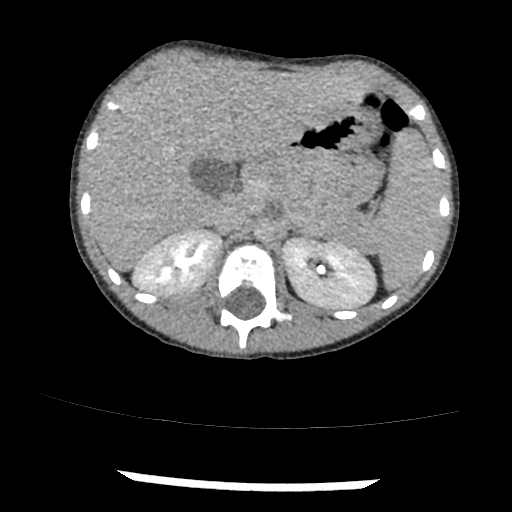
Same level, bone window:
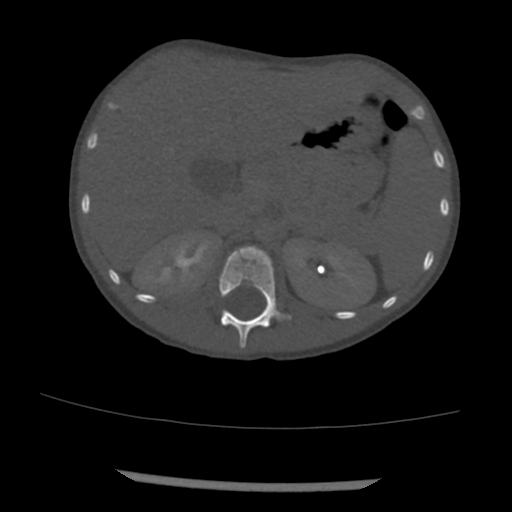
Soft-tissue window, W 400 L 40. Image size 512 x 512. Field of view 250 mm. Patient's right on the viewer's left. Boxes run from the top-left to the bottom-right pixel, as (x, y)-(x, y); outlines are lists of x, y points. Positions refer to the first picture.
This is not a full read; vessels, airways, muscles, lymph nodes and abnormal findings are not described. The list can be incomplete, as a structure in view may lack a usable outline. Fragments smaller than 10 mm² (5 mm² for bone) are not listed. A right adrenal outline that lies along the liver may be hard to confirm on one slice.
Transverse CT slice, 4-year-old male, IV contrast given.
Outlined structures:
| Organ or tissue | Where |
|---|---|
| Spinal canal | (226, 287)-(264, 320) |
| Liver | outline (177, 68) (343, 75) (366, 79) (374, 88) (365, 92) (353, 105) (316, 119) (244, 159) (227, 160) (215, 156) (192, 159) (186, 167) (187, 175) (201, 194) (217, 203) (213, 222) (209, 226) (189, 227) (164, 236) (150, 246) (132, 268) (123, 271) (106, 257) (94, 234) (89, 183) (92, 164) (105, 130) (126, 99) (148, 79) |
| Gallbladder | (189, 158)-(236, 197) |
| Spleen | outline (406, 128) (414, 128) (422, 135) (439, 177) (440, 232) (437, 243) (423, 256) (420, 270) (401, 286) (388, 289) (384, 285) (379, 255) (381, 232) (378, 219) (386, 200) (394, 140) |
| Stomach | outline (345, 109) (360, 109) (370, 112) (378, 124) (378, 139) (367, 145) (344, 150) (305, 151) (270, 160) (261, 158) (266, 150) (286, 138) |
| Pancreas | (234, 194)-(263, 215); (252, 163)-(288, 195); (324, 210)-(379, 253) |
| Duodenum | (221, 192)-(236, 205); (240, 155)-(260, 181) |
| Small intestine | outline (366, 147) (384, 167) (384, 178) (378, 189) (355, 207) (333, 212) (321, 237) (307, 237) (296, 232) (280, 206) (281, 200) (290, 191) (288, 173) (282, 160) (308, 152) (342, 152) |
| Large intestine | outline (378, 91) (392, 96) (410, 119) (409, 125) (398, 130) (393, 135) (390, 145) (390, 156) (387, 160) (383, 160) (378, 157) (371, 147) (381, 138) (380, 123) (378, 119) (371, 110) (359, 108) (357, 106) (367, 93) |
| Right kidney | outline (189, 229) (210, 230) (221, 239) (221, 247) (208, 279) (195, 289) (174, 295) (160, 295) (137, 288) (132, 282) (132, 273) (145, 253) (162, 239) |
| Left kidney | outline (289, 238) (335, 242) (364, 255) (376, 279) (374, 296) (367, 303) (350, 309) (321, 308) (302, 300) (292, 287) (282, 259) (282, 246) |
| Bones | (81, 193)-(90, 214); (86, 132)-(98, 149); (108, 102)-(118, 109); (108, 269)-(120, 284); (135, 293)-(155, 303); outline (244, 246) (255, 246) (264, 251) (270, 258) (273, 268) (276, 309) (281, 314) (291, 317) (280, 320) (272, 317) (267, 327) (260, 325) (252, 327) (247, 333) (245, 346) (240, 347) (237, 329) (231, 324) (221, 324) (222, 310) (228, 311) (238, 319) (248, 320) (259, 315) (266, 306) (263, 294) (253, 285) (251, 280) (243, 279) (226, 295) (220, 294) (219, 277) (226, 260) (233, 251); (335, 311)-(356, 319); (382, 295)-(396, 308); (409, 105)-(424, 119); (423, 250)-(434, 270); (433, 149)-(444, 168); (440, 197)-(449, 216) |
| Skin surface | outline (178, 40) (206, 41) (286, 57) (367, 56) (401, 73) (423, 94) (435, 112) (453, 153) (458, 175) (459, 212) (447, 261) (435, 282) (415, 305) (356, 343) (318, 355) (291, 359) (236, 359) (188, 351) (146, 333) (114, 308) (88, 271) (74, 239) (70, 219) (73, 153) (86, 116) (106, 86) (146, 52) |